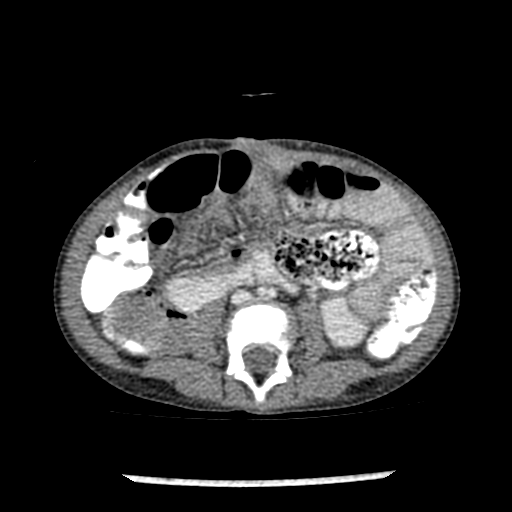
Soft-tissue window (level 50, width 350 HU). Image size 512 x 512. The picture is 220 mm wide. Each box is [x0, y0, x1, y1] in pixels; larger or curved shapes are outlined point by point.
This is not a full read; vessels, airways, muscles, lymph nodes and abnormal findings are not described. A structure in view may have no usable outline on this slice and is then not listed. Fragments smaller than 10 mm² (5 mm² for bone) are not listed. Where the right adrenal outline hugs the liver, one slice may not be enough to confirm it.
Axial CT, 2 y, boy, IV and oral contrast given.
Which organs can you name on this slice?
Small intestine and large intestine.
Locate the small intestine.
Outline 234,146 291,152 281,181 300,200 342,201 351,192 375,194 386,186 399,195 415,218 435,263 415,266 393,284 377,321 355,351 337,353 332,350 320,308 314,299 292,297 277,286 265,284 241,286 207,303 197,319 192,348 183,356 154,353 118,332 110,306 121,294 144,286 154,275 147,227 155,215 145,199 149,184 176,157 with a hole 286,216 309,220 353,219 376,227 383,234 380,238 383,259 378,274 368,282 353,284 340,292 307,288 290,281 273,266 265,240 234,247 219,258 198,266 180,271 169,269 180,257 209,247 226,233; 57.4 cm².
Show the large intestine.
Outline 163,164 143,193 145,206 153,215 145,227 152,267 150,278 137,287 117,294 103,310 87,310 81,298 80,281 100,230 131,189; outline 106,312 110,314 115,330 120,337 135,342 142,346 151,353 151,356 144,359 137,359 120,351 110,344 101,335 96,326 99,319; outline 281,227 312,236 337,228 363,231 379,242 381,257 378,270 371,279 356,281 339,290 299,283 282,273 272,260 270,241 274,232; outline 302,158 325,160 354,172 378,176 383,182 376,191 351,190 342,199 306,199 293,193 284,181 287,168; outline 421,267 433,267 438,273 435,298 423,329 410,343 402,346 393,357 373,358 366,351 365,343 382,316 393,288 413,270; 35.1 cm².
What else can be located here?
- Bones: outline 253,305 269,305 278,308 285,314 287,322 280,338 288,344 285,357 291,372 285,381 272,385 260,401 246,382 227,373 230,359 227,339 228,333 232,329 232,320 241,309 with a hole 266,341 277,346 282,353 278,360 276,372 258,388 244,371 241,350 250,342
- Skin surface: outline 250,138 307,140 362,156 410,186 443,225 459,272 457,315 439,352 424,369 398,389 368,403 329,411 285,415 190,411 121,391 97,375 68,344 56,317 52,288 64,240 84,209 117,178 159,152 192,142 224,143